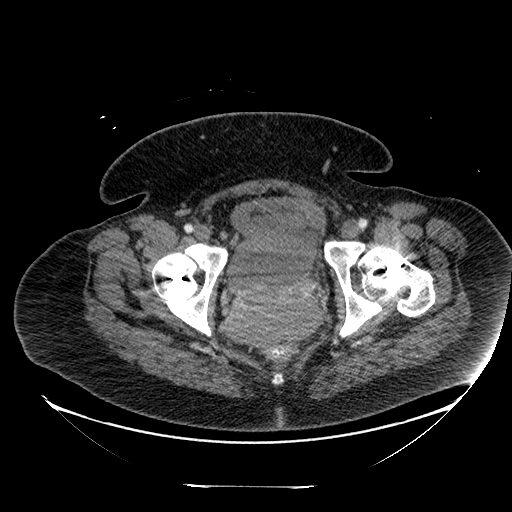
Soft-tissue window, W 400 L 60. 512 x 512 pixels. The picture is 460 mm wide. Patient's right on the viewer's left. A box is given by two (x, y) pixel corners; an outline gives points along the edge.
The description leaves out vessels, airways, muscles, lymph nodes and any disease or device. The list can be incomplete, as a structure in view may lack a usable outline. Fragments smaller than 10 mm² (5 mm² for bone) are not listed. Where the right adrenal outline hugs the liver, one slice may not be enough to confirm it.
Axial CT image, girl, 15 years old, with intravenous contrast.
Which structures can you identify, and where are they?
- Rectum: (263, 342)-(298, 364)
- Uterus and cervix: (240, 279)-(280, 314)
- Right femoral head: (151, 253)-(197, 302)
- Left femoral head: outline (381, 245) (395, 250) (410, 263) (431, 275) (434, 302) (419, 315) (409, 316) (397, 309) (399, 300) (406, 299) (410, 294) (411, 287) (407, 283) (402, 284) (387, 300) (382, 302) (372, 299) (364, 292) (363, 277) (358, 267) (358, 260) (369, 250)
- Other bones: outline (193, 244) (223, 248) (227, 252) (226, 262) (216, 277) (208, 301) (206, 317) (211, 332) (210, 335) (198, 330) (175, 315) (166, 303) (168, 301) (171, 303) (182, 302) (194, 293) (198, 294) (204, 285) (206, 272) (184, 253) (185, 249); outline (331, 241) (359, 242) (365, 246) (356, 261) (349, 268) (350, 284) (354, 292) (371, 302) (376, 302) (382, 308) (381, 311) (368, 319) (356, 331) (345, 336) (340, 334) (340, 329) (346, 317) (344, 294) (334, 268) (326, 260) (324, 255) (324, 246) (327, 242)
- Skin surface: outline (249, 111) (318, 114) (358, 127) (381, 141) (392, 158) (387, 170) (362, 175) (363, 181) (457, 198) (475, 206) (495, 225) (511, 246) (511, 287) (492, 355) (469, 387) (425, 397) (338, 429) (302, 435) (240, 437) (279, 434) (218, 435) (152, 421) (93, 397) (28, 358) (13, 322) (19, 282) (31, 263) (56, 240) (69, 232) (101, 222) (134, 204) (130, 200) (114, 205) (102, 199) (100, 183) (109, 166) (130, 146) (157, 130) (212, 114)